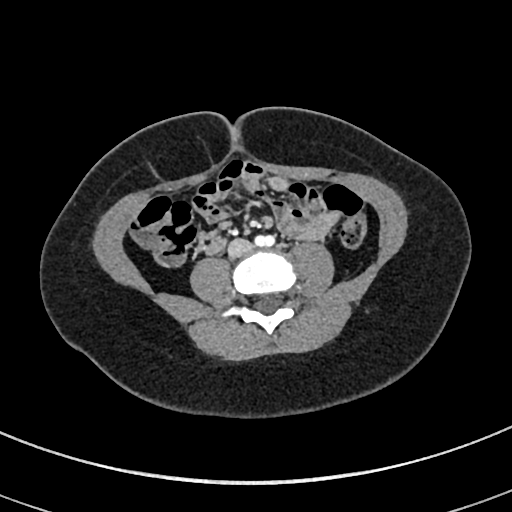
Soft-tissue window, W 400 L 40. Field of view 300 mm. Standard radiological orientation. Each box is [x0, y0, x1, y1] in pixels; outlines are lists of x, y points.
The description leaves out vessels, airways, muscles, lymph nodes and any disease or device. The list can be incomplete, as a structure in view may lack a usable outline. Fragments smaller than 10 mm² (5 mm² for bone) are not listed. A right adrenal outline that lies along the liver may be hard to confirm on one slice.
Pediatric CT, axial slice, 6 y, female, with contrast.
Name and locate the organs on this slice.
| Organ or tissue | Where |
|---|---|
| Small intestine | outline 233,158 260,164 266,169 268,178 280,176 316,187 324,208 328,212 341,214 341,217 321,239 285,237 276,227 270,204 252,194 238,179 227,195 215,203 231,216 208,224 195,209 191,198 202,183 214,179 219,169 |
| Large intestine | outline 157,194 168,194 174,200 185,200 194,212 198,236 187,251 185,262 179,267 160,266 153,259 152,253 138,245 128,233 131,220 141,207; [321, 182, 367, 249] |
| Bones | outline 232,308 239,310 245,308 251,311 257,311 265,316 270,316 281,308 290,308 293,311 293,315 289,318 280,321 274,327 271,333 268,333 265,328 256,321 244,321 241,315 238,313 224,315; [233, 252, 295, 293] |
| Skin surface | outline 269,106 304,108 349,122 437,175 454,193 467,220 471,253 465,279 442,332 427,354 404,376 370,395 319,411 265,419 192,415 158,407 120,387 60,335 46,311 40,290 40,259 44,243 84,176 107,152 130,135 181,114 209,111 235,117 |